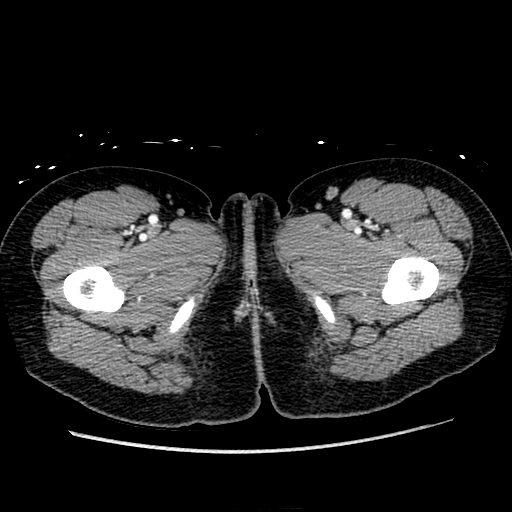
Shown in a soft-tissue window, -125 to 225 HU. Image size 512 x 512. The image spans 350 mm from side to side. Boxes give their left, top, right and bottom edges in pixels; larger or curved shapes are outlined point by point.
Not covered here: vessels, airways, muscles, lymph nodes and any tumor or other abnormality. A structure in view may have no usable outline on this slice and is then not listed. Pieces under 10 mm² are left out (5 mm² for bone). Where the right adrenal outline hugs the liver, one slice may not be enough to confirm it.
Axial CT image, 15 y, female, with intravenous contrast.
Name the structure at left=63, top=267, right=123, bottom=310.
Right proximal femur.
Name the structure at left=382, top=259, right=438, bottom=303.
Left proximal femur.
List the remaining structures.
- Other bones: outline (191, 299) (193, 301) (193, 307) (188, 318) (177, 330) (172, 332) (170, 330) (170, 326) (176, 314) (179, 309); outline (316, 297) (319, 297) (325, 301) (329, 306) (334, 317) (334, 320) (332, 322) (327, 320) (316, 305)
- Skin surface: outline (390, 156) (424, 160) (454, 174) (481, 198) (510, 240) (510, 296) (501, 326) (489, 353) (468, 369) (393, 407) (356, 417) (288, 422) (287, 418) (264, 403) (248, 418) (229, 425) (148, 429) (119, 423) (89, 411) (39, 382) (26, 367) (1, 295) (0, 241) (22, 206) (54, 179) (94, 166) (131, 166) (181, 178) (199, 188) (215, 204) (234, 194) (257, 193) (282, 203) (302, 181) (322, 170)